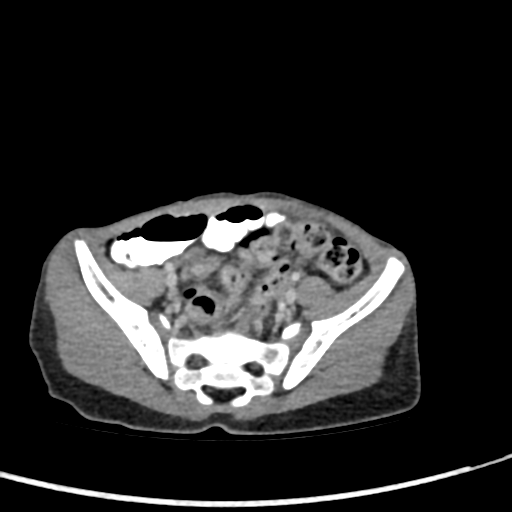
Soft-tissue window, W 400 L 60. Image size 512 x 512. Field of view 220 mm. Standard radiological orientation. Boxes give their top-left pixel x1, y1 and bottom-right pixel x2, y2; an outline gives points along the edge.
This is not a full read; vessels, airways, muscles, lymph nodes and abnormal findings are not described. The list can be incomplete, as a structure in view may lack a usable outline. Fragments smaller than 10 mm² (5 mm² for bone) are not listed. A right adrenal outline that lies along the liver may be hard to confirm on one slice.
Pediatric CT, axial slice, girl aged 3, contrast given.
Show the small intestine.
Outline [242, 203, 256, 204, 268, 211, 282, 214, 286, 218, 271, 225, 260, 225, 249, 230, 227, 252, 219, 252, 206, 247, 201, 239, 208, 228, 209, 217, 218, 210]; 4.2 cm².
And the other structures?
Large intestine: outline [198, 211, 207, 215, 208, 221, 204, 232, 181, 253, 171, 256, 162, 264, 127, 267, 116, 262, 112, 257, 110, 244, 119, 233, 161, 213]; outline [302, 220, 322, 224, 332, 234, 346, 238, 357, 248, 362, 268, 352, 282, 340, 284, 329, 277, 316, 264, 317, 254, 306, 258, 283, 251, 281, 254, 291, 262, 287, 283, 267, 313, 254, 319, 247, 330, 240, 331, 235, 325, 248, 309, 254, 288, 268, 270, 266, 268, 255, 272, 235, 308, 224, 317, 204, 326, 194, 324, 187, 317, 181, 292, 183, 287, 195, 281, 181, 278, 185, 265, 210, 254, 222, 255, 224, 265, 236, 256, 236, 245, 252, 230, 283, 221]; 25.7 cm²
Gonad (ovary): x1=184 y1=247 x2=205 y2=261
Bones: outline [76, 240, 82, 240, 85, 243, 98, 267, 111, 284, 124, 297, 147, 312, 148, 322, 159, 336, 163, 348, 167, 367, 166, 379, 157, 377, 151, 371, 122, 329, 90, 293, 76, 254]; outline [229, 332, 264, 344, 285, 344, 288, 348, 287, 362, 277, 375, 267, 375, 273, 384, 269, 393, 254, 395, 246, 404, 234, 406, 232, 402, 246, 392, 244, 386, 220, 387, 205, 383, 199, 388, 211, 403, 203, 404, 198, 400, 194, 389, 181, 389, 175, 383, 174, 376, 178, 367, 170, 359, 168, 343, 171, 338, 192, 341] with a hole [192, 352, 203, 355, 210, 361, 210, 365, 198, 371, 187, 370, 183, 363] with a hole [252, 360, 263, 365, 266, 373, 261, 378, 255, 379, 241, 369, 243, 363]; x1=282 y1=323 x2=299 y2=339; outline [391, 257, 398, 260, 404, 269, 386, 297, 367, 315, 344, 330, 330, 344, 309, 372, 293, 387, 286, 389, 283, 386, 284, 378, 294, 358, 310, 336, 312, 322, 333, 317, 353, 305, 377, 281]
Skin surface: outline [261, 192, 284, 193, 325, 207, 389, 243, 406, 258, 416, 285, 421, 372, 419, 395, 410, 408, 366, 423, 292, 435, 169, 434, 92, 421, 51, 393, 32, 351, 29, 330, 42, 267, 61, 238, 80, 228, 156, 214, 207, 194, 245, 196]